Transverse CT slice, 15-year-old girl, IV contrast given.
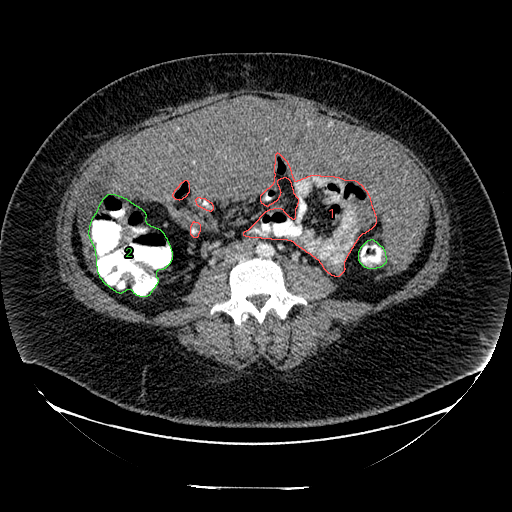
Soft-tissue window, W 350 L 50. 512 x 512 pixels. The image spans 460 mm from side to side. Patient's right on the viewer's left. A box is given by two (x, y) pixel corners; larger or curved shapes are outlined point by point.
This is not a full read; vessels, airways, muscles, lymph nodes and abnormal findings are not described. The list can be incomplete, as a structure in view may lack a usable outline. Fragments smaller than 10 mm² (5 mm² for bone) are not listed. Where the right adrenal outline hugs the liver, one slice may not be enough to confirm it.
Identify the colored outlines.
1: small intestine
2: large intestine
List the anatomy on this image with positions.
Small intestine: outline (184, 180) (187, 180) (189, 183) (189, 192) (182, 199) (175, 199) (172, 196) (172, 194) (179, 184); outline (193, 221) (198, 222) (200, 224) (200, 231) (197, 237) (193, 237) (190, 234) (190, 226); outline (197, 197) (205, 198) (211, 202) (213, 205) (213, 209) (209, 211) (198, 206) (195, 201); outline (277, 152) (287, 161) (295, 181) (310, 175) (334, 176) (355, 180) (367, 191) (376, 223) (358, 238) (339, 276) (328, 273) (317, 259) (290, 240) (243, 235) (269, 209) (281, 208) (293, 219) (295, 217) (298, 199) (285, 177) (277, 181) (281, 192) (276, 201) (268, 206) (260, 201) (260, 195) (274, 181)
Large intestine: outline (107, 194) (126, 198) (141, 208) (146, 214) (146, 222) (160, 229) (170, 245) (172, 259) (165, 268) (156, 272) (158, 282) (147, 296) (136, 295) (130, 289) (116, 292) (102, 281) (97, 272) (95, 250) (88, 230) (92, 217); outline (370, 239) (376, 241) (383, 247) (385, 251) (386, 262) (380, 267) (367, 268) (364, 267) (358, 260) (358, 251) (360, 247) (367, 240)
Bones: outline (257, 258) (270, 260) (277, 265) (282, 273) (285, 289) (291, 295) (303, 298) (306, 303) (294, 303) (283, 318) (273, 307) (266, 312) (261, 322) (251, 312) (245, 311) (247, 317) (239, 325) (230, 314) (222, 309) (211, 313) (214, 306) (227, 302) (231, 297) (230, 273) (233, 268) (241, 261) with a hole (253, 293) (268, 293) (270, 295) (259, 312) (246, 300) (246, 297)
Skin surface: outline (220, 52) (305, 54) (359, 68) (416, 99) (457, 140) (492, 202) (511, 258) (511, 287) (500, 331) (488, 362) (475, 377) (390, 411) (337, 425) (293, 429) (201, 427) (172, 423) (117, 407) (22, 358) (2, 296) (0, 239) (4, 213) (28, 163) (63, 118) (100, 88) (160, 62)